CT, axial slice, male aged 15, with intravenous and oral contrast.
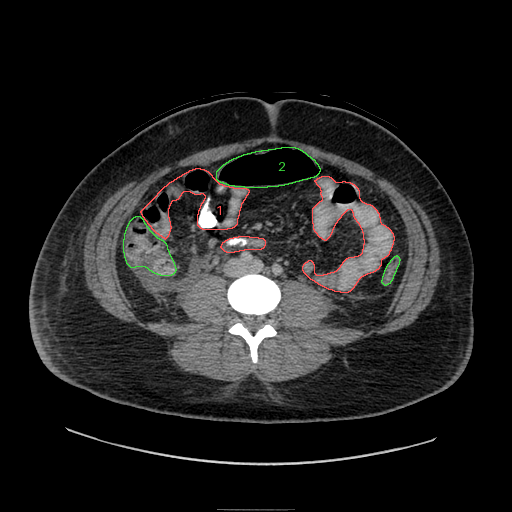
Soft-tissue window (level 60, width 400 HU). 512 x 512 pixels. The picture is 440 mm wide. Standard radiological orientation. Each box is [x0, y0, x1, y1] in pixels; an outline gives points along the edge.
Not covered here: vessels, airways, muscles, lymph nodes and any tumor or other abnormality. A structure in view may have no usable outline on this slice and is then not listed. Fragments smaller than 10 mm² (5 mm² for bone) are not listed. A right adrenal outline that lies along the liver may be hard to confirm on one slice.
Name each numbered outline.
1: small intestine
2: large intestine
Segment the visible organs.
- Small intestine: outline 195,168 208,171 220,184 249,190 241,204 237,224 227,229 200,228 197,225 197,214 205,196 202,193 194,194 184,191 169,206 168,216 171,228 165,239 151,228 140,211 169,182; outline 238,236 263,238 265,240 265,245 261,249 245,249 234,252 226,252 220,247 222,242 225,240; outline 321,176 329,176 336,182 354,184 359,190 360,199 377,210 381,223 388,227 394,236 391,250 381,260 379,268 362,276 348,292 328,289 310,279 302,270 303,264 311,260 317,275 333,272 346,258 359,255 363,248 363,233 350,209 337,221 326,240 314,231 312,208 322,199 320,188 314,180; 69.2 cm²
- Large intestine: outline 135,216 140,216 149,229 166,243 176,268 173,274 160,275 144,266 130,267 126,263 123,252 124,233 129,221; outline 281,147 295,147 305,152 318,164 319,173 307,179 267,187 234,186 216,179 216,171 233,158 255,151; outline 396,255 400,259 399,264 390,283 384,285 381,282 384,270 390,260; 40.9 cm²
- Bones: outline 248,274 263,276 271,280 278,287 280,298 273,309 263,314 248,314 240,312 232,307 228,301 228,290 236,280; outline 236,323 240,323 247,329 252,336 254,336 266,324 269,324 276,332 275,335 265,337 258,344 257,360 255,362 252,360 250,355 250,347 247,342 240,335 233,334 229,331 229,329
- Skin surface: outline 227,96 254,96 267,101 299,98 354,110 394,132 435,175 463,224 473,260 473,344 464,370 450,386 417,403 374,417 305,423 242,423 236,420 193,419 109,401 63,381 45,366 32,340 28,298 36,260 68,197 104,157 145,126 181,108